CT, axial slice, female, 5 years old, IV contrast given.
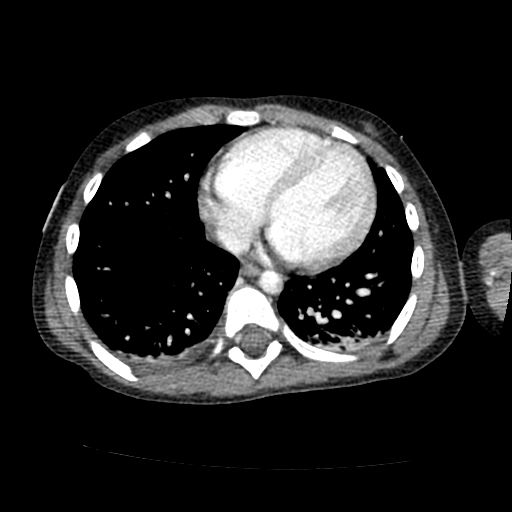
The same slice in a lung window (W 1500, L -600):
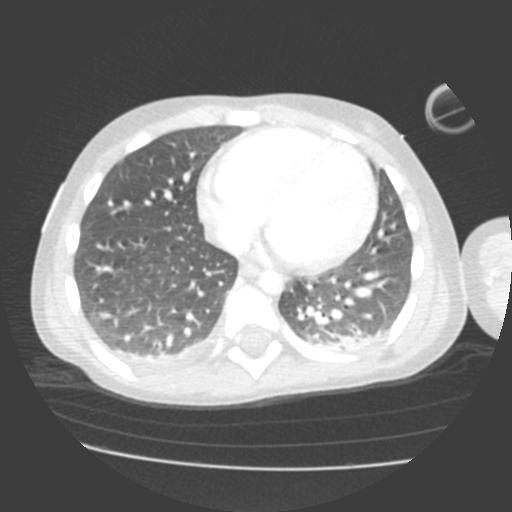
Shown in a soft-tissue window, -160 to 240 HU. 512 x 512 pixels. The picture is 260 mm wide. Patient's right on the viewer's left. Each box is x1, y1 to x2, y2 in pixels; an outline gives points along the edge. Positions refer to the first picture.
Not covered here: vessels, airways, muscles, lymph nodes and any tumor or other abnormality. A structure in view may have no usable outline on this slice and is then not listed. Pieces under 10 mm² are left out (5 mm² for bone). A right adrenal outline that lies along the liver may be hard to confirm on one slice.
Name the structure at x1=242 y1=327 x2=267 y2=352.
Spinal canal.
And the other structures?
- Right lung: outline [202, 126, 238, 126, 241, 129, 222, 142, 208, 159, 195, 189, 197, 217, 203, 226, 203, 237, 237, 261, 237, 274, 223, 295, 216, 321, 204, 337, 195, 339, 178, 351, 171, 348, 174, 335, 170, 331, 164, 340, 155, 338, 148, 351, 110, 345, 85, 315, 74, 277, 74, 256, 80, 243, 82, 217, 110, 169, 124, 157, 163, 134] with a hole [97, 265, 109, 265, 112, 270, 98, 273] with a hole [192, 280, 204, 293, 202, 296, 194, 288, 189, 289] with a hole [187, 311, 194, 314, 199, 326, 185, 319]
- Left lung: outline [375, 169, 382, 169, 389, 179, 411, 234, 410, 282, 405, 301, 395, 318, 374, 333, 368, 333, 354, 323, 348, 324, 345, 332, 339, 331, 334, 324, 343, 314, 336, 307, 325, 312, 321, 302, 315, 306, 308, 305, 303, 310, 298, 307, 299, 320, 307, 317, 315, 323, 313, 332, 306, 331, 300, 335, 280, 313, 280, 295, 295, 278, 304, 279, 306, 288, 311, 290, 320, 276, 341, 266, 360, 248, 372, 229, 378, 210] with a hole [376, 270, 379, 276, 374, 281, 363, 277, 367, 271] with a hole [381, 279, 385, 283, 381, 288, 374, 288, 369, 297, 359, 298, 353, 293, 356, 287]
- Heart: outline [270, 126, 298, 128, 348, 144, 362, 155, 369, 167, 375, 198, 369, 229, 350, 255, 324, 272, 299, 274, 248, 261, 216, 241, 202, 223, 199, 186, 211, 158, 236, 136]
- Esophagus: x1=247 y1=266 x2=256 y2=276
- Bones: x1=65 y1=277 x2=79 y2=312; x1=66 y1=225 x2=79 y2=252; x1=84 y1=174 x2=101 y2=202; outline [92, 343, 100, 345, 115, 358, 125, 364, 128, 367, 129, 372, 135, 379, 126, 379, 109, 368, 94, 353]; x1=126 y1=133 x2=149 y2=150; x1=214 y1=339 x2=222 y2=353; x1=225 y1=287 x2=278 y2=336; x1=228 y1=110 x2=258 y2=125; outline [274, 341, 280, 344, 281, 347, 277, 355, 269, 362, 256, 378, 241, 364, 234, 361, 229, 356, 229, 351, 232, 348, 236, 347, 242, 352, 243, 356, 246, 359, 257, 360, 262, 358, 267, 353, 268, 346]; outline [284, 326, 286, 326, 298, 339, 311, 346, 335, 354, 351, 356, 352, 359, 336, 362, 319, 360, 308, 357, 300, 352, 288, 340, 284, 334]; x1=332 y1=127 x2=356 y2=143; x1=386 y1=166 x2=404 y2=192; outline [412, 296, 415, 296, 416, 299, 413, 311, 401, 332, 393, 341, 389, 342, 388, 340, 391, 335, 392, 326, 408, 300]; x1=406 y1=204 x2=418 y2=229; x1=411 y1=247 x2=424 y2=276
- Skin surface: outline [280, 94, 344, 102, 386, 122, 409, 147, 429, 177, 453, 228, 460, 235, 466, 236, 490, 222, 510, 222, 510, 304, 499, 324, 488, 328, 467, 323, 438, 357, 402, 377, 217, 405, 164, 403, 124, 395, 101, 385, 78, 366, 57, 355, 44, 342, 36, 326, 32, 309, 32, 280, 42, 231, 52, 203, 86, 147, 115, 120, 156, 102, 196, 96, 243, 99]